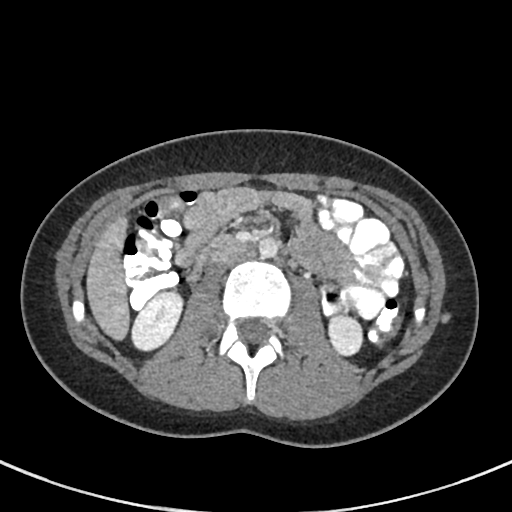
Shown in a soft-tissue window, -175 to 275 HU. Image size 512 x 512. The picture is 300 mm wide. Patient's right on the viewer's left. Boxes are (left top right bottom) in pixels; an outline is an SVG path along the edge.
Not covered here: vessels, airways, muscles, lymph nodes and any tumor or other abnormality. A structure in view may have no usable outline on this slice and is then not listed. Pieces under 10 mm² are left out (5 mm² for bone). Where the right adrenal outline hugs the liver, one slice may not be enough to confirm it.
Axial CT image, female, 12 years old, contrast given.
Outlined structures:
Liver at outline M124 217L127 218V224L120 249L119 267L125 287L128 328L124 337L114 339L101 328L92 313L87 294V271L96 243L104 230L116 220Z; 12.5 cm². Large intestine at outline M180 190H195L199 193L195 202L181 215L182 233L172 258L180 283L176 287L156 292L135 312L130 307L122 273L124 240L137 209L144 201Z; outline M388 298H397L401 301L404 308V316L396 335L382 349H378L367 339L366 334L371 323Z; 23.4 cm². Right kidney at outline M164 291H174L182 297L183 305L177 323L170 336L161 345L152 350L140 349L132 340V328L136 317L155 295Z; 7.3 cm². The small intestine is at outline M230 186L292 192L309 198L326 194L358 202L364 207L366 218H378L384 222L401 254L405 268L397 294L386 297L370 320L348 313L325 315L320 299V278L301 267L285 246L292 215L273 205H263L238 216L198 250L188 267L176 265L175 254L188 233L183 225L184 213L198 201L201 192Z; 48.9 cm². Duodenum: outline M220 233L231 234L233 237L227 242L214 248L203 263L201 274L198 280L194 283H187L185 280L186 276L196 256L211 239Z; 2.4 cm². Left kidney: outline M336 315H344L353 318L359 323L361 327V345L359 349L351 355H342L338 353L333 348L330 342L328 331L329 322L331 318Z; 3.9 cm². Bones at (73 301 83 320); outline M247 262L275 266L286 280L290 293L287 310L282 316L268 318L249 315L233 320L236 340L245 346L250 358H253L260 348L268 345L272 336L280 344L281 354L276 352L275 359L259 371L252 399L247 396L246 375L242 366L227 354V350L220 353L222 338L230 322V317L223 308L226 282L235 267Z; (415 308 424 321). Skin surface at outline M245 128L319 134L350 142L383 156L415 178L443 206L465 240L475 268L479 297L477 329L471 351L460 372L434 401L392 429L334 447H299L245 433L189 438L150 433L111 419L73 397L45 369L29 342L20 304L26 254L46 215L73 187L104 166L149 146L193 134Z.